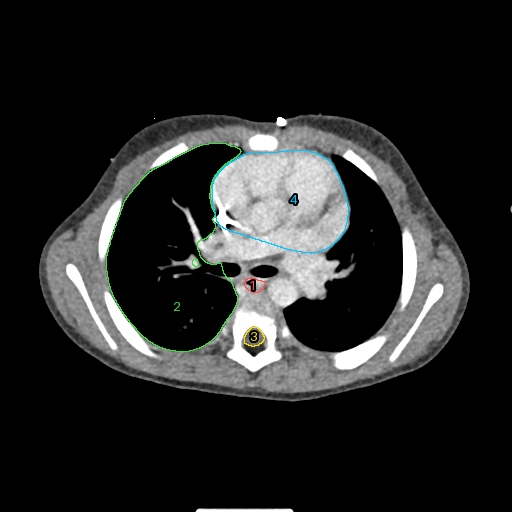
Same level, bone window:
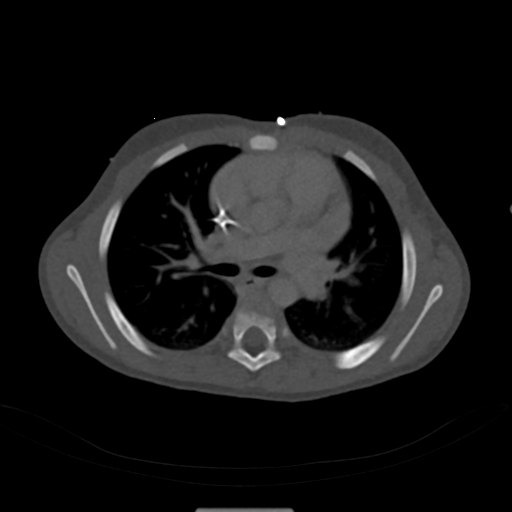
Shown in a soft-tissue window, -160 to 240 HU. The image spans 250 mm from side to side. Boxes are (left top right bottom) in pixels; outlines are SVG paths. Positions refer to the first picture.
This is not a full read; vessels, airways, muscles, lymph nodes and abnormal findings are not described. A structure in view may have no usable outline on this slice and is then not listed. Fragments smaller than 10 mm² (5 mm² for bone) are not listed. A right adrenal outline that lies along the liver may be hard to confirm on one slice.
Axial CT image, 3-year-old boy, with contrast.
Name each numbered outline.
1: esophagus
2: right lung
3: spinal canal
4: heart
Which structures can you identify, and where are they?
Right lung: outline M208 143H226L241 151L212 180L209 197L215 212L212 219L215 228L197 243L199 254L206 262L221 263L223 272L233 285L237 302L211 341L189 351L169 350L143 337L121 311L108 283L106 255L123 202L139 181L152 169Z
Heart: outline M286 150H308L328 159L345 192L348 206L345 229L332 245L318 252L286 249L230 231L216 221L212 183L218 172L248 152Z
Esophagus: (243 277 265 292)
Spinal canal: (244 327 264 346)
Left lung: outline M338 158L362 172L387 201L401 239V282L389 314L370 335L345 349H320L293 333L284 311L303 298L312 302L326 301L336 280L350 284L358 282L352 276L359 261L353 251L347 262L329 256L352 225V200L346 180L336 164Z
Skeleton: outline M70 264L77 269L89 300L106 332L114 342V347H112L108 343L92 316L88 305L80 291L68 276L66 268Z; outline M117 202L119 203V211L105 252L101 255L98 248V243L102 225L108 211Z; outline M106 294H108L111 297L123 316L145 343L150 352L149 354L143 353L134 347L120 332L108 310L105 299Z; (155 144 186 164); outline M241 309L270 318L275 327L273 346L278 352L279 358L255 370L247 368L231 358L228 354L234 346V322L237 312Z with a hole M251 326L258 327L265 334L268 340L267 347L255 356L250 355L241 346L243 334Z; (249 134 277 149); (282 328 288 336); outline M378 337H382L384 339L383 343L377 351L365 361L349 369H342L336 365L335 358L339 353L354 348Z; (345 151 374 177); outline M438 284L442 287V292L440 296L422 317L410 338L398 355L394 359H392L391 356L393 352L418 319L430 291L434 286Z; (402 233 416 303)
Outer skin contour: outline M190 114H223L279 125L299 116L327 114L356 120L380 132L413 171L455 239L467 267V303L457 327L441 350L424 365L380 383L315 399L276 401L181 389L147 381L117 371L79 347L58 324L44 298L40 285V258L44 247L60 223L90 193L116 153L137 132L161 120Z